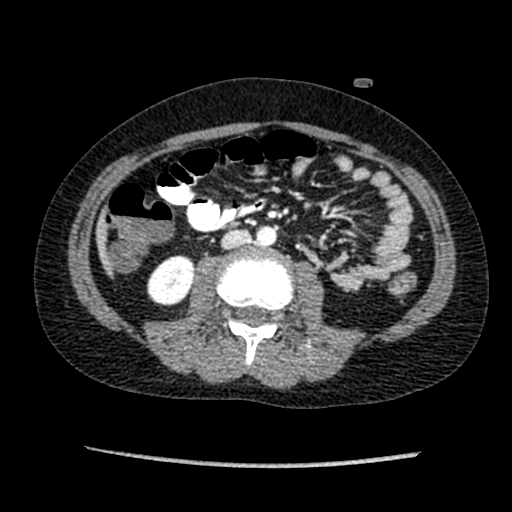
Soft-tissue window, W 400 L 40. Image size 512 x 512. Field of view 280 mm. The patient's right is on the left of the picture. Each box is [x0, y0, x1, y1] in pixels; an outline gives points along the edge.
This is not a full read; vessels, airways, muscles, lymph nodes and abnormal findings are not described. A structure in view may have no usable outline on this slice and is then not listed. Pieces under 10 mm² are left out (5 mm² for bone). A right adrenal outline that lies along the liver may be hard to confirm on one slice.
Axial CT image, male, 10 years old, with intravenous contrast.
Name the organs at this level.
Liver, large intestine, right kidney and small intestine.
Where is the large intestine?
Outline 130,181 139,183 151,197 162,200 172,207 175,230 169,239 150,247 147,259 140,266 129,273 122,273 115,270 110,262 109,249 115,233 108,222 108,209 115,188; outline 406,271 412,271 416,274 416,288 413,291 403,295 392,295 388,289 388,282 394,276.
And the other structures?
- Liver: outline 104,206 106,207 105,248 111,267 111,277 107,274 102,264 96,242 97,222 100,212
- Right kidney: outline 173,256 183,256 191,262 193,267 193,278 191,284 186,294 178,302 172,304 157,303 148,293 149,279 154,270 162,262
- Small intestine: outline 277,128 305,133 319,148 318,157 296,180 290,179 294,166 292,161 275,160 267,164 269,175 249,172 234,162 225,171 210,173 195,184 200,194 219,206 230,200 248,203 265,198 267,201 263,209 235,218 217,229 197,231 188,223 184,206 174,205 159,195 156,189 159,173 184,152 194,148 214,148 236,136 258,139 265,132; outline 341,156 351,158 354,168 365,166 372,175 379,170 388,172 390,180 399,185 407,195 412,211 409,237 404,249 411,257 411,263 386,280 366,279 355,291 339,287 325,271 309,260 303,249 305,246 313,250 324,263 345,253 348,256 342,266 345,269 358,264 374,265 377,262 376,252 361,234 366,230 379,228 386,221 387,203 372,184 371,175 365,180 354,181 350,173 339,169 334,157
- Bones: outline 242,259 246,262 249,260 254,262 267,260 281,265 290,280 289,283 292,288 289,301 277,309 268,309 255,303 243,306 233,305 224,299 218,293 218,285 227,271 226,268; outline 231,321 243,323 252,328 259,327 261,325 274,325 276,328 272,336 262,338 258,342 255,348 253,359 250,363 246,362 247,342 242,336 235,334 231,330 229,326 229,323
- Skin surface: outline 243,77 299,80 356,94 415,131 458,181 483,237 489,290 479,338 466,360 444,380 391,401 320,409 283,409 237,400 168,399 132,393 94,381 69,364 49,341 36,308 34,258 44,215 64,177 98,140 145,108 203,84